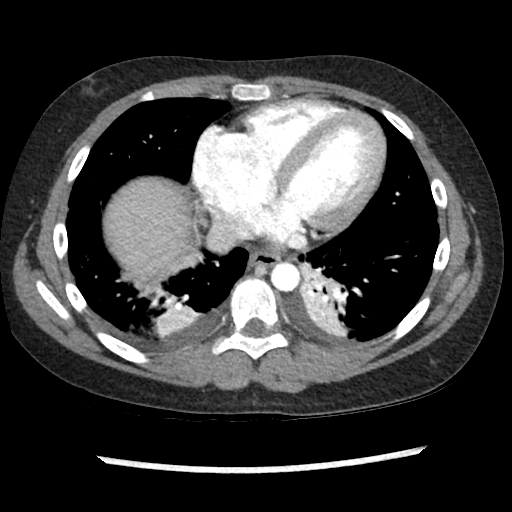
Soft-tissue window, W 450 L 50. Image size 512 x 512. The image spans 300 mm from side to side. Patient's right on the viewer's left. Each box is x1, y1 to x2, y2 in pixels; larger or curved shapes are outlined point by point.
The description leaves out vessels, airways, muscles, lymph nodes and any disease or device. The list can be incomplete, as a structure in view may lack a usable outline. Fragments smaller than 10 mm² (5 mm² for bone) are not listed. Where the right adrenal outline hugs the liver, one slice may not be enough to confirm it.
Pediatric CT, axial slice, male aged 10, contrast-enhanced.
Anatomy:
The right lung is at outline [164, 98, 223, 100, 229, 107, 198, 136, 185, 181, 162, 173, 141, 173, 121, 183, 105, 201, 99, 201, 101, 242, 117, 270, 113, 281, 134, 290, 125, 299, 131, 304, 132, 311, 137, 301, 144, 299, 147, 302, 138, 323, 131, 321, 126, 328, 120, 328, 89, 305, 76, 283, 68, 257, 68, 202, 92, 147, 109, 126, 133, 106]; outline [236, 248, 243, 249, 247, 253, 245, 268, 233, 283, 225, 298, 213, 307, 205, 311, 198, 311, 188, 303, 190, 299, 188, 293, 178, 295, 168, 288, 170, 279, 185, 270, 190, 268, 194, 270, 199, 266, 204, 266, 207, 261, 218, 267, 220, 258, 227, 256]; x1=206 y1=253 x2=212 y2=259; 56.7 cm². Liver: outline [141, 176, 160, 176, 183, 187, 194, 209, 195, 224, 189, 254, 160, 273, 135, 277, 125, 271, 111, 254, 104, 240, 102, 224, 111, 197, 124, 184]; 25.6 cm². Heart: outline [286, 97, 324, 98, 363, 110, 381, 127, 386, 148, 377, 187, 356, 217, 331, 238, 301, 252, 281, 251, 218, 233, 204, 219, 192, 181, 196, 144, 211, 123, 246, 104]; 82.1 cm². Spinal canal at outline [253, 317, 260, 318, 266, 324, 265, 334, 260, 338, 250, 337, 244, 332, 243, 327, 245, 323]. Esophagus: outline [256, 250, 268, 250, 274, 252, 280, 255, 281, 259, 272, 267, 253, 266, 250, 264, 250, 256]; 1.6 cm². Left lung: outline [376, 113, 411, 145, 429, 185, 438, 233, 431, 271, 417, 300, 390, 329, 370, 339, 360, 339, 356, 330, 346, 322, 346, 308, 350, 295, 363, 298, 364, 292, 349, 281, 344, 283, 327, 274, 326, 266, 316, 264, 317, 261, 309, 254, 347, 230, 380, 189, 388, 161, 388, 138, 374, 115] with a hole [340, 246, 342, 254, 339, 258, 336, 254, 324, 260, 321, 258, 323, 253] with a hole [392, 253, 400, 253, 403, 257, 380, 261]; 45.5 cm². Bones: outline [39, 281, 46, 287, 64, 308, 68, 314, 68, 317, 64, 318, 60, 316, 43, 298, 37, 286, 37, 283]; outline [57, 224, 62, 224, 64, 226, 67, 237, 67, 247, 61, 257, 57, 255, 53, 244, 53, 231]; outline [69, 283, 76, 287, 85, 301, 85, 305, 81, 310, 76, 309, 72, 305, 67, 296, 66, 285]; outline [84, 147, 88, 148, 87, 156, 78, 173, 71, 180, 69, 180, 68, 172, 71, 163, 76, 154]; outline [99, 333, 109, 335, 131, 346, 142, 354, 146, 360, 143, 362, 136, 362, 122, 357, 108, 348, 100, 340, 98, 337]; x1=143 y1=92 x2=153 y2=99; outline [248, 280, 259, 280, 271, 290, 275, 300, 277, 319, 268, 326, 260, 318, 252, 317, 239, 330, 239, 333, 245, 337, 253, 338, 266, 338, 279, 333, 287, 344, 268, 349, 256, 358, 242, 349, 232, 347, 215, 353, 213, 348, 217, 347, 220, 342, 229, 338, 236, 331, 232, 315, 232, 297, 236, 288]; outline [239, 84, 266, 86, 269, 91, 269, 95, 261, 99, 238, 99, 234, 96, 233, 90]; outline [383, 110, 386, 110, 401, 119, 411, 131, 412, 137, 409, 138, 400, 131, 387, 118]; outline [425, 298, 427, 298, 429, 302, 423, 315, 408, 331, 397, 338, 396, 330, 399, 324, 416, 305]; outline [435, 179, 438, 179, 443, 184, 446, 191, 447, 201, 445, 206, 443, 207, 436, 203, 432, 194, 431, 184]; outline [445, 238, 449, 242, 450, 248, 448, 260, 442, 269, 436, 269, 434, 267, 434, 258, 436, 251, 440, 243]. Skin surface at outline [325, 54, 378, 60, 425, 84, 462, 122, 486, 167, 501, 220, 503, 272, 487, 328, 462, 367, 436, 390, 411, 401, 356, 413, 294, 417, 278, 414, 184, 414, 141, 407, 81, 389, 40, 364, 16, 338, 1, 297, 0, 240, 1, 213, 16, 168, 30, 136, 49, 106, 83, 77, 133, 58, 187, 56, 215, 60, 269, 60].